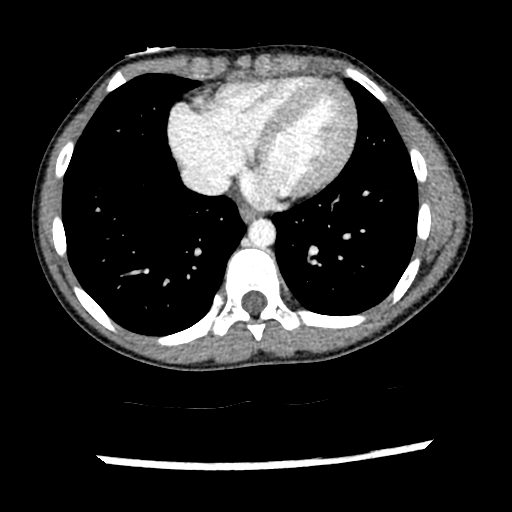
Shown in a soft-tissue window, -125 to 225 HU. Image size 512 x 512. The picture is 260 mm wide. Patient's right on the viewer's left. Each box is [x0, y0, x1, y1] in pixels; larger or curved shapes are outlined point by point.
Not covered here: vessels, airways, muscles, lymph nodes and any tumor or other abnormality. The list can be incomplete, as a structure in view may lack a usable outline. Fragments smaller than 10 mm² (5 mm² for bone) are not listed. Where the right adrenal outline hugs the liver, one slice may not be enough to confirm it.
CT, axial slice, girl aged 10, contrast-enhanced.
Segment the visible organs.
Right lung: outline 145,74 169,74 197,83 180,92 169,105 165,123 169,153 179,180 187,189 202,196 228,198 245,227 225,262 221,282 204,315 188,327 164,335 139,333 121,325 82,286 68,258 62,219 64,177 88,123 110,93 with a hole 138,267 148,267 150,272 147,275 118,277 123,271; 77.2 cm²
Heart: outline 283,74 327,74 336,76 344,84 355,107 356,134 349,157 340,171 309,198 277,211 260,209 246,202 238,203 227,194 212,195 190,189 182,178 168,140 168,116 173,105 188,92 215,82; 53.6 cm²
Esophagus: [239, 204, 263, 223]
Spinal canal: [243, 293, 264, 312]
Left lung: outline 347,81 362,86 383,107 397,131 415,178 417,220 409,260 391,290 362,311 330,315 303,305 288,286 276,257 278,230 272,218 275,214 290,212 317,196 339,176 352,157 358,139 358,108 with a hole 339,191 341,199 331,212 329,203 with a hole 311,243 320,249 320,268 305,261 307,247; 48.3 cm²
Bones: [52, 218, 65, 254]; [55, 143, 72, 176]; outline 75,288 82,290 101,308 113,327 112,330 101,324 80,303 75,292; [108, 72, 125, 90]; outline 242,250 258,250 270,257 276,271 279,297 288,310 295,314 299,324 292,329 286,329 273,317 263,319 260,314 268,304 267,298 261,291 251,289 241,297 241,307 249,316 247,320 234,321 222,335 214,332 213,321 204,335 191,341 175,345 162,344 159,341 161,338 185,330 201,320 212,309 217,295 221,303 215,316 220,315 228,300 226,282 229,264; [248, 324, 264, 339]; [299, 311, 363, 328]; outline 349,69 355,70 373,82 381,90 385,96 385,99 382,100 378,98 361,83 350,76 347,72 347,70; outline 416,259 418,260 418,267 414,278 399,299 394,301 393,295 398,282 408,266; [411, 149, 426, 180]; [418, 204, 430, 238]
Skin surface: outline 272,44 321,46 348,54 393,86 423,114 449,147 467,185 472,229 465,255 447,285 418,313 381,339 339,357 305,363 187,371 159,367 123,355 95,339 69,315 41,267 31,219 33,192 44,153 61,123 86,92 107,70 131,54 156,47 245,48